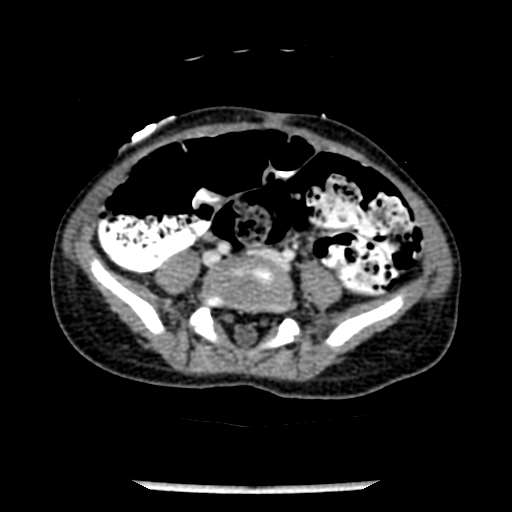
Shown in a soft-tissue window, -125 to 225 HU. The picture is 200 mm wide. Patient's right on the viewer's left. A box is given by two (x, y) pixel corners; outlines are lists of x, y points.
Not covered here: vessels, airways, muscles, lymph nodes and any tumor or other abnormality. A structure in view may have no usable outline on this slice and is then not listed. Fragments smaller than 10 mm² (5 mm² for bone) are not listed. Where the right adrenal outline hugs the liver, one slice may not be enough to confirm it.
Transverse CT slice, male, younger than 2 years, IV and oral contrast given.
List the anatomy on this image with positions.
- Large intestine: outline (244, 128) (259, 128) (264, 132) (269, 165) (279, 176) (291, 175) (320, 150) (334, 150) (373, 166) (400, 189) (419, 221) (424, 247) (419, 261) (399, 276) (393, 290) (377, 296) (349, 291) (316, 258) (307, 231) (293, 232) (283, 242) (265, 248) (236, 248) (221, 240) (210, 243) (198, 240) (148, 272) (121, 267) (106, 255) (96, 233) (97, 215) (112, 189) (138, 159) (175, 140)
- Small intestine: (266, 127)-(316, 174)
- Skeleton: outline (95, 260) (118, 283) (152, 307) (163, 328) (161, 331) (158, 333) (154, 333) (151, 331) (128, 303) (97, 279) (91, 269) (92, 263); (190, 307)-(216, 340); (267, 318)-(299, 346); outline (398, 296) (401, 298) (402, 303) (392, 314) (365, 325) (339, 345) (333, 346) (327, 342) (331, 334) (341, 323) (350, 318) (371, 311)
- Outer skin contour: outline (215, 106) (311, 114) (341, 122) (376, 144) (433, 201) (453, 234) (461, 267) (455, 330) (447, 349) (433, 365) (363, 396) (312, 400) (242, 387) (177, 388) (143, 383) (110, 373) (75, 349) (58, 323) (50, 292) (52, 248) (66, 209) (83, 186) (138, 132) (166, 118)